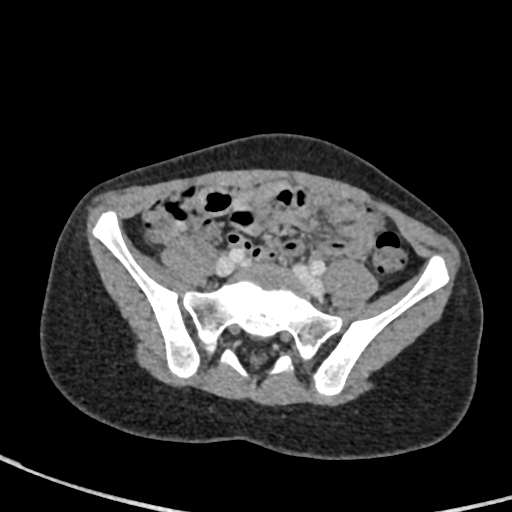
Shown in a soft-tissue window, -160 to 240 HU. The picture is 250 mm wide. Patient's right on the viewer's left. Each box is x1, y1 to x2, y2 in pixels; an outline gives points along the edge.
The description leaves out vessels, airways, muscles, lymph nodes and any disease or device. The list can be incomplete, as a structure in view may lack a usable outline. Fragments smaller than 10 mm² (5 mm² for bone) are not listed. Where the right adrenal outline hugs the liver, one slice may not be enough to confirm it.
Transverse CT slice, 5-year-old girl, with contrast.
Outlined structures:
| Organ or tissue | Where |
|---|---|
| Small intestine | outline [279, 179, 308, 191, 362, 202, 379, 210, 384, 222, 374, 234, 371, 249, 360, 258, 330, 254, 319, 249, 319, 242, 342, 236, 328, 220, 323, 207, 316, 212, 318, 223, 311, 231, 288, 222, 268, 227, 253, 236, 232, 226, 227, 215, 208, 215, 199, 206, 200, 192, 206, 186, 218, 185, 229, 189]; outline [229, 232, 236, 233, 247, 238, 253, 244, 262, 245, 270, 248, 277, 248, 285, 240, 298, 239, 303, 243, 304, 251, 301, 254, 295, 256, 279, 255, 273, 259, 254, 259, 241, 247, 231, 245, 227, 241, 226, 235] |
| Large intestine | outline [191, 185, 198, 187, 197, 205, 199, 209, 206, 216, 215, 220, 215, 234, 211, 238, 206, 238, 194, 233, 187, 233, 168, 241, 152, 242, 148, 238, 142, 222, 144, 208, 156, 198]; outline [383, 230, 392, 230, 399, 235, 400, 244, 408, 256, 407, 262, 401, 270, 386, 274, 379, 273, 373, 265, 375, 253, 375, 237, 379, 232] |
| Skeleton | outline [110, 211, 116, 216, 121, 237, 134, 261, 148, 277, 177, 295, 177, 305, 183, 325, 199, 359, 195, 371, 187, 377, 177, 375, 169, 367, 162, 330, 146, 294, 128, 269, 93, 233, 102, 214]; outline [242, 281, 266, 291, 289, 291, 319, 312, 339, 318, 341, 325, 308, 358, 301, 355, 294, 336, 286, 329, 264, 336, 251, 333, 237, 323, 226, 325, 221, 330, 210, 353, 184, 305, 184, 296, 188, 292, 215, 292, 225, 285]; x1=222 y1=350 x2=246 y2=375; x1=272 y1=356 x2=291 y2=373; outline [434, 256, 439, 256, 444, 261, 448, 280, 389, 321, 368, 342, 337, 393, 326, 395, 318, 391, 314, 376, 352, 323, 377, 316, 398, 303, 418, 282] |
| Outer skin contour | outline [261, 133, 307, 135, 349, 150, 428, 205, 453, 229, 463, 244, 482, 303, 478, 372, 465, 415, 438, 442, 390, 457, 334, 461, 287, 455, 241, 441, 181, 443, 153, 440, 125, 433, 90, 417, 68, 401, 50, 379, 39, 342, 42, 304, 56, 243, 80, 200, 97, 185, 130, 170] |